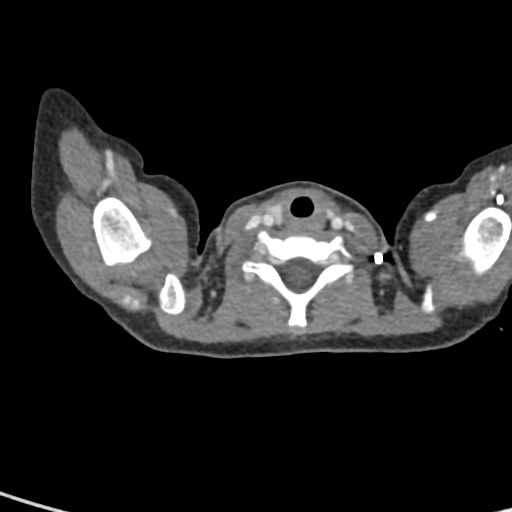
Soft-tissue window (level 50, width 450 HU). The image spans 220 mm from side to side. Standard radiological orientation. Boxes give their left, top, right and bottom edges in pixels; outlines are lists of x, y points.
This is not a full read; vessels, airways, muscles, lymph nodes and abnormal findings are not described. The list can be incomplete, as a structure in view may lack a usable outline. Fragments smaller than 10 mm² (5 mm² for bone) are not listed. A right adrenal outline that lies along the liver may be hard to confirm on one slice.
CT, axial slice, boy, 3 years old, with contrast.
On this slice:
[{"structure": "spinal canal", "location": ["left=281, top=258, right=317, bottom=292"]},
{"structure": "esophagus", "location": ["left=288, top=220, right=320, bottom=230"]},
{"structure": "skeleton", "location": ["outline (107, 198) (119, 200) (131, 212) (143, 234) (150, 241) (149, 247) (129, 262) (117, 262) (108, 265) (98, 244) (93, 227) (93, 215) (96, 206)", "left=160, top=274, right=184, bottom=313", "outline (246, 262) (265, 263) (270, 265) (276, 271) (284, 286) (295, 294) (303, 294) (308, 291) (314, 285) (320, 274) (331, 265) (348, 265) (351, 269) (333, 281) (326, 283) (308, 300) (304, 310) (306, 323) (305, 325) (300, 326) (290, 325) (288, 323) (292, 310) (290, 302) (273, 285) (263, 280) (256, 273) (245, 271) (243, 266)", "outline (263, 231) (271, 238) (277, 238) (283, 241) (294, 236) (307, 237) (317, 242) (329, 243) (338, 236) (341, 238) (340, 244) (348, 255) (345, 255) (341, 250) (337, 249) (334, 250) (324, 262) (314, 261) (303, 256) (295, 256) (281, 260) (273, 256) (269, 252) (267, 246) (260, 241) (258, 235)", "left=424, top=289, right=432, bottom=311", "left=463, top=207, right=510, bottom=272"]},
{"structure": "outer skin contour", "location": ["outline (55, 90) (73, 96) (104, 128) (130, 144) (152, 170) (182, 185) (202, 217) (209, 222) (250, 194) (281, 184) (301, 182) (345, 194) (377, 220) (390, 224) (422, 190) (452, 178) (483, 154) (510, 144) (510, 301) (492, 321) (466, 339) (426, 351) (216, 358) (149, 347) (122, 329) (71, 282) (50, 254) (34, 221) (30, 182) (36, 117) (44, 96)"]}]